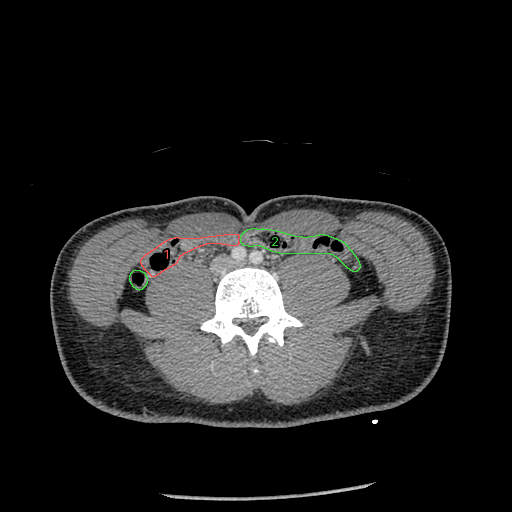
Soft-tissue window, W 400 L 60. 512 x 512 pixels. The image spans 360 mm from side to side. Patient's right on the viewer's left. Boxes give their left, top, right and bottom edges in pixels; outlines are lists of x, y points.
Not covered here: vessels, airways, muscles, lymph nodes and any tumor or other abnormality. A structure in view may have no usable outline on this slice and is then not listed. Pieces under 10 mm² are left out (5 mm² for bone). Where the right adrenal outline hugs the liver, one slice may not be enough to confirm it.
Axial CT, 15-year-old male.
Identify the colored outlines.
1: small intestine
2: large intestine
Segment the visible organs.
Small intestine: outline (224, 234) (238, 234) (239, 243) (237, 245) (220, 243) (207, 243) (201, 245) (181, 255) (175, 264) (155, 276) (151, 276) (140, 263) (141, 258) (145, 254) (170, 238) (200, 238)
Large intestine: outline (133, 270) (140, 270) (144, 272) (147, 277) (147, 283) (142, 289) (136, 289) (132, 286) (129, 281) (129, 275); outline (251, 228) (276, 230) (303, 237) (319, 234) (331, 236) (341, 240) (349, 247) (358, 259) (360, 267) (357, 271) (352, 271) (329, 253) (279, 253) (259, 245) (243, 245) (240, 242) (240, 235) (245, 230)
Skeleton: outline (241, 268) (256, 268) (272, 275) (281, 293) (284, 309) (299, 321) (298, 327) (287, 326) (284, 329) (281, 345) (264, 333) (258, 341) (257, 350) (252, 353) (240, 335) (237, 334) (224, 343) (217, 334) (202, 328) (203, 324) (215, 315) (216, 292) (220, 281) (226, 274) with a hole (261, 315) (269, 319) (252, 336) (232, 322) (235, 317)
Outer skin contour: outline (293, 194) (396, 204) (421, 215) (440, 235) (451, 267) (449, 328) (440, 365) (421, 391) (389, 409) (290, 427) (216, 427) (199, 423) (135, 421) (98, 409) (76, 391) (60, 361) (50, 311) (54, 266) (63, 246) (76, 231) (112, 212) (196, 196) (217, 196) (251, 209) (268, 200)